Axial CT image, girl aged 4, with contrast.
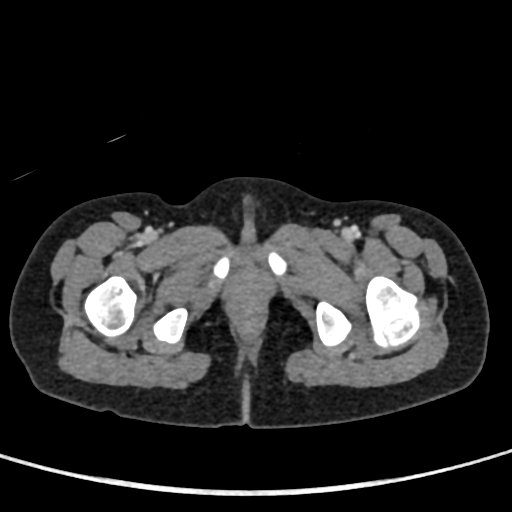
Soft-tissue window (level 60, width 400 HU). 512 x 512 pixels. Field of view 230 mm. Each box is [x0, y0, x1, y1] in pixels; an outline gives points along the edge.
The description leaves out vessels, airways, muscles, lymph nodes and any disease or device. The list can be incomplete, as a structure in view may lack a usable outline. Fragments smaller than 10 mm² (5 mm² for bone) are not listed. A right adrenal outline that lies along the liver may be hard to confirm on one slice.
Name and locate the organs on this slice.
| Organ or tissue | Where |
|---|---|
| Upper right femur | outline 113,275 121,276 125,280 137,296 137,300 130,326 119,335 109,336 100,332 90,321 86,314 84,302 88,294 95,287; area 4.7 cm² |
| Upper left femur | outline 376,276 384,276 390,279 400,288 412,294 417,302 419,325 410,338 397,346 382,346 374,340 374,329 365,296 370,280; area 5.8 cm² |
| Remaining bones | outline 178,308 183,308 187,312 186,320 179,339 174,343 158,339 154,333 154,325 166,314; [214, 257, 228, 278]; [268, 252, 285, 274]; outline 320,302 326,302 340,311 351,326 346,336 335,345 326,345 319,336 316,321 316,310 |
| Body surface (skin) | outline 234,177 280,180 327,199 400,203 423,210 448,226 475,267 488,308 487,350 475,378 460,391 406,413 358,425 287,432 241,427 192,431 141,425 111,415 80,411 44,394 33,383 16,354 10,336 9,312 20,272 47,227 70,208 95,198 143,192 180,201 216,182 |